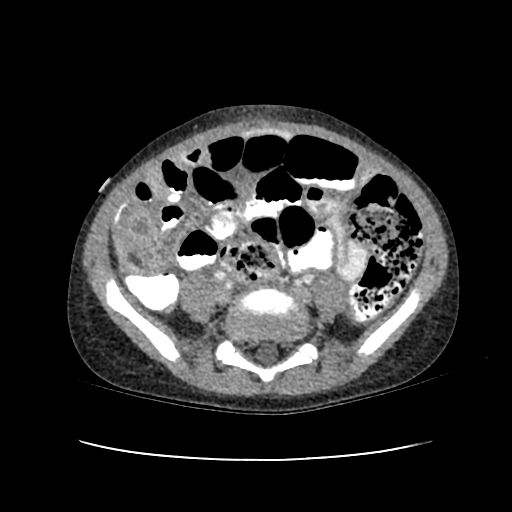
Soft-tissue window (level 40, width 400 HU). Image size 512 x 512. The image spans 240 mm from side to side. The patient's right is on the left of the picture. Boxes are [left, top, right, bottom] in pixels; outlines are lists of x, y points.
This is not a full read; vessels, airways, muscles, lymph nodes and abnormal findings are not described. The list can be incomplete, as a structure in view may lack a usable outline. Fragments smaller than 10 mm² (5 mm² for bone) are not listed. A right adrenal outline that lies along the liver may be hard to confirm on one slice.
Pediatric CT, axial slice, boy aged 3, IV contrast given.
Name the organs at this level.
Large intestine and small intestine.
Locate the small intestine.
Outline 253,127 280,127 318,134 372,161 338,213 342,235 366,253 363,266 356,275 348,283 323,270 292,276 286,272 277,248 259,237 235,238 220,244 215,252 217,266 211,272 195,270 180,277 173,269 163,268 121,274 112,237 138,205 149,205 154,201 154,187 144,173 164,158 193,144.
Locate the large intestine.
Outline 141,179 148,182 151,186 154,194 153,199 146,204 138,203 118,231 113,234 110,234 112,221 119,205 133,188 136,182; [124, 270, 179, 315]; [217, 239, 281, 284]; outline 372,168 389,172 413,200 423,223 425,243 414,277 391,309 369,323 357,325 348,313 347,295 366,264 367,252 344,235 340,214 357,193 363,175.
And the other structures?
Bones: outline 111,280 114,281 122,296 133,309 170,339 179,354 174,360 168,359 162,355 149,338 134,323 108,304 106,297 106,285; outline 225,341 228,341 233,346 234,350 245,360 262,369 270,369 283,363 297,352 304,344 307,343 311,344 315,348 317,356 314,359 313,358 309,363 300,364 281,371 277,371 270,380 265,381 254,371 224,363 220,359 218,359 216,355 217,349 220,344; [243, 290, 292, 313]; outline 414,290 418,294 419,299 413,311 371,353 366,354 360,352 359,350 361,346 370,335 387,321 402,306
Skin surface: outline 249,104 308,108 345,122 409,167 441,205 457,254 459,296 456,320 439,356 422,373 403,385 373,397 312,411 279,415 242,414 125,392 97,376 80,356 68,323 70,268 80,228 104,183 136,153 172,128 212,110